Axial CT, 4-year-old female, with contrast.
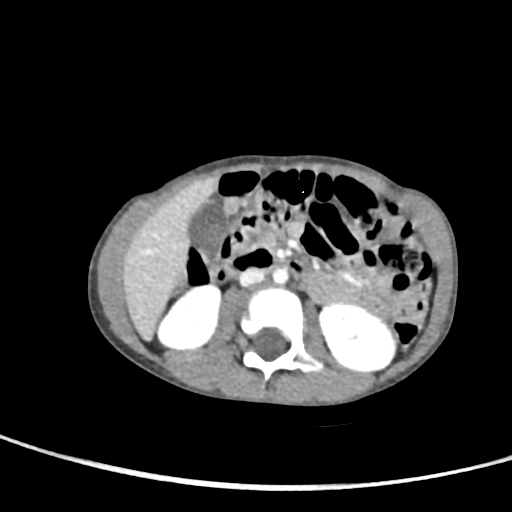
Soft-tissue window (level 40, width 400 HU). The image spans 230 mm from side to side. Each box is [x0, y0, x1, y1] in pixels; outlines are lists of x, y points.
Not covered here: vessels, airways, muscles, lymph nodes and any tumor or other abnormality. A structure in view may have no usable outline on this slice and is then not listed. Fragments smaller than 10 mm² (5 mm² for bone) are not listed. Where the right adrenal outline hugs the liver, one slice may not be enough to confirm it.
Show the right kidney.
Outline 205,285 215,286 220,292 217,322 211,337 199,347 188,350 174,349 162,344 157,334 166,314 185,293; area 6.0 cm².
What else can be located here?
Liver: outline 211,177 215,178 213,187 187,216 184,226 185,257 151,335 145,339 132,319 125,289 123,268 128,247 140,225 163,202 184,187; area 13.0 cm²
Large bowel: outline 276,166 315,166 353,176 385,193 417,227 433,262 431,277 416,282 403,272 386,271 375,250 332,200 311,199 303,218 291,219 283,234 265,229 248,247 233,253 225,262 233,275 230,280 222,284 201,283 172,296 171,291 186,262 188,246 197,250 205,260 215,262 224,238 230,232 230,223 250,202 262,174; [390, 320, 421, 352]; area 26.1 cm²
Gallbladder: [187, 201, 228, 260]; area 3.5 cm²
Small bowel: outline 246,167 256,168 259,170 260,174 253,192 247,202 231,217 226,209 209,195 214,190 220,174 227,170; outline 312,200 332,202 375,252 384,272 403,274 416,284 431,280 423,321 381,317 353,301 318,303 299,284 307,271 306,263 300,257 302,249 299,244 292,238 278,247 258,241 266,231 284,236 292,221 302,221 306,217; area 21.5 cm²
Duodenum: [228, 245, 276, 272]; [286, 258, 305, 275]; area 2.4 cm²
Left kidney: outline 338,303 360,306 387,326 393,336 396,350 392,360 385,367 364,371 353,369 336,360 320,325 319,313 324,307; area 7.9 cm²
Bone: outline 279,288 292,293 299,300 303,318 303,348 308,355 321,364 321,367 309,371 304,371 299,367 278,368 266,379 261,369 247,366 244,363 245,354 251,351 264,361 271,362 291,348 291,340 275,326 262,326 254,333 247,333 242,328 242,320 250,318 249,306 254,295
Body surface (skin): outline 248,156 322,156 346,160 425,194 441,209 450,224 457,253 455,308 445,337 416,370 386,389 340,405 298,407 254,403 210,397 175,386 132,362 104,336 90,309 88,272 97,242 114,215 133,197 187,170 210,162